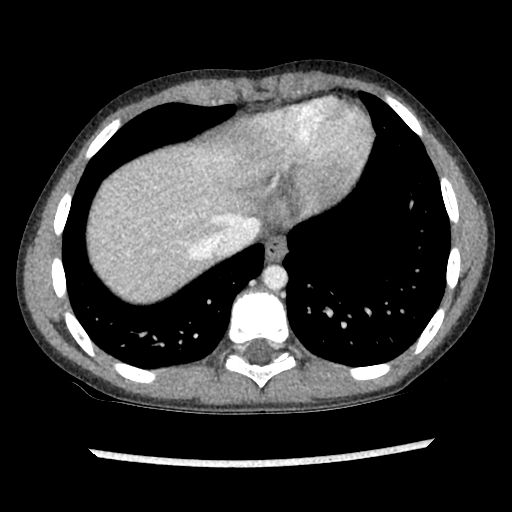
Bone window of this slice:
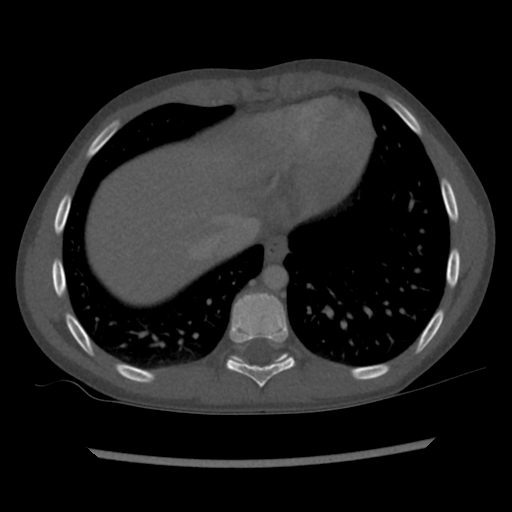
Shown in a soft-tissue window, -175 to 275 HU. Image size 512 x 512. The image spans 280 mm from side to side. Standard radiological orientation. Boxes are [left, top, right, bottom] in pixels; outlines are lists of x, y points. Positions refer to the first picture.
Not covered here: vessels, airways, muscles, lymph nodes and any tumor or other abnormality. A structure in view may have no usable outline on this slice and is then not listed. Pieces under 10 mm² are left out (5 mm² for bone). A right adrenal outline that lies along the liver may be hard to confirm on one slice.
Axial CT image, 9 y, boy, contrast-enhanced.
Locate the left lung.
Outline 362,93 386,104 423,145 435,171 449,223 449,252 443,294 414,340 386,361 350,365 311,351 294,332 288,318 286,289 290,276 284,259 290,253 289,234 301,226 334,215 362,180 378,136 370,112 360,97 with a hole 410,192 415,201 409,212 407,204 with a hole 325,305 334,311 331,320 321,312 with a hole 341,319 348,322 345,330 339,326.
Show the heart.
Outline 330,94 346,96 360,105 373,130 373,142 349,191 337,202 298,220 280,159 270,140 255,129 236,126 232,122 241,113 275,110.
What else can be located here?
- Right lung: outline 172,103 205,108 228,105 234,110 224,119 189,137 164,143 124,161 99,182 89,203 83,228 85,256 92,274 120,302 134,308 148,308 170,300 208,271 256,244 263,248 263,263 261,270 233,297 225,330 206,355 197,359 161,359 144,367 124,361 103,349 76,316 66,283 62,243 72,200 88,163 124,125 148,110 with a hole 144,329 149,333 143,338 129,332 with a hole 153,333 166,344 163,348 150,345
- Liver: outline 226,129 251,130 269,142 279,161 289,194 293,211 290,225 263,238 259,219 238,213 219,213 213,217 219,227 188,249 193,258 212,259 214,262 179,287 151,301 140,303 123,298 101,278 88,253 87,226 98,190 113,173 146,154 196,141
- Spinal canal: [243, 338, 275, 363]
- Esophagus: [266, 236, 285, 261]
- Bones: [51, 258, 65, 297]; outline 66,193 70,196 69,210 63,228 59,234 57,234 53,227 53,220 57,206; outline 67,312 76,319 86,333 92,345 94,354 93,355 90,355 82,348 68,329 65,319 65,314; outline 114,120 119,121 119,125 115,131 91,156 87,157 86,152 90,144 96,136; outline 117,363 126,364 151,372 155,376 148,383 135,382 124,377 116,370 115,364; outline 284,353 291,356 295,364 289,369 283,370 270,377 261,387 250,377 236,371 229,370 226,367 226,362 232,355 240,357 250,365 257,365 262,367 269,365; [230, 293, 287, 343]; [350, 364, 389, 380]; outline 387,97 396,100 414,116 421,128 420,135 414,131 390,105 387,101; outline 440,309 443,310 444,315 439,329 425,347 421,351 416,353 416,346 420,336 431,319; [441, 178, 458, 222]; [446, 248, 460, 287]
- Skin surface: outline 299,60 348,62 390,78 438,121 477,176 493,220 493,257 483,298 460,337 413,382 391,396 336,409 297,413 216,414 142,407 104,395 63,370 41,349 24,321 17,296 16,268 30,214 78,134 110,101 150,80 189,70 253,70